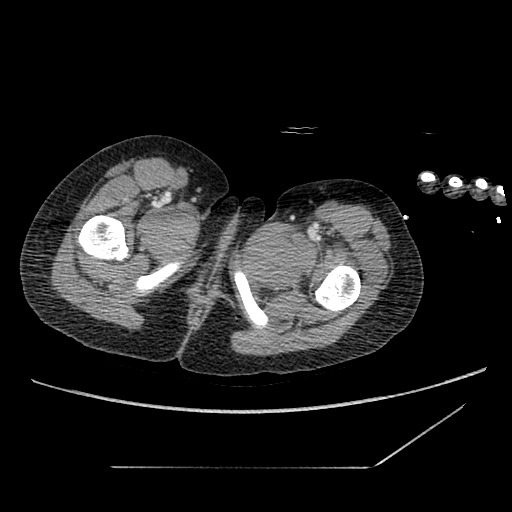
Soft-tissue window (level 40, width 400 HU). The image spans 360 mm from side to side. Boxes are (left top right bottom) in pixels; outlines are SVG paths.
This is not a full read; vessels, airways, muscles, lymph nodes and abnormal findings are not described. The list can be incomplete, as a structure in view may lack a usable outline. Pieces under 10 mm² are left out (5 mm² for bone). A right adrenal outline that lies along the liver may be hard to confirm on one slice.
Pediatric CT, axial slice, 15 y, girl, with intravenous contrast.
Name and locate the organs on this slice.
Right proximal femur at (79 216 127 258); about 8.2 cm² on this slice. Left proximal femur at (315 266 359 310); about 7.2 cm² on this slice. The other bones are at outline M171 263H177V267L175 270L156 285L149 289L143 290L137 287L136 284L141 276H146L156 272L164 266Z; outline M237 272H241L245 276L254 301L267 317V321L262 326H259L255 323L246 311L235 281V275Z; (423 173 434 181); (449 177 461 187); (476 179 487 188). The outer skin contour is at outline M151 135L181 140L205 154L222 171L233 195L254 198L264 204L266 220L275 212L278 199L301 184L352 179L381 190L402 213L421 260L423 286L411 320L379 349L357 359L300 373L234 377L192 373L172 361H143L104 353L45 323L28 303L20 276L22 247L36 213L56 186L90 156L117 142Z; (420 173 501 201).